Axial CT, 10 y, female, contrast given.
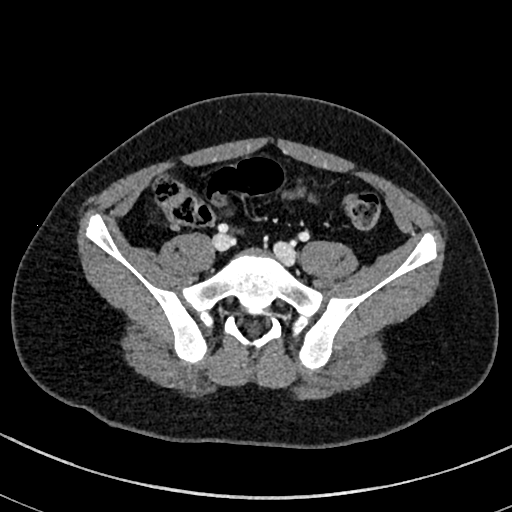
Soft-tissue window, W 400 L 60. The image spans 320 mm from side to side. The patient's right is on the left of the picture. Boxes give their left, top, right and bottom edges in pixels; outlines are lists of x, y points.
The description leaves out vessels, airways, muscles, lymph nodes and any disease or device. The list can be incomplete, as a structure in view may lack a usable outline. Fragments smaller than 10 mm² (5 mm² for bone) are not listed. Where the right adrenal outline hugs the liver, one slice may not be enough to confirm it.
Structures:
- Small intestine: outline (298, 178) (301, 178) (306, 185) (315, 193) (319, 199) (318, 203) (309, 203) (303, 198) (285, 200) (280, 197) (284, 188) (292, 186)
- Large intestine: outline (253, 155) (269, 156) (282, 165) (286, 177) (279, 188) (251, 197) (231, 192) (227, 205) (217, 206) (210, 203) (216, 218) (215, 224) (210, 227) (181, 226) (176, 231) (169, 227) (170, 222) (162, 213) (151, 190) (154, 178) (167, 174) (205, 201) (206, 180) (214, 170); outline (363, 191) (376, 192) (379, 196) (381, 204) (380, 214) (375, 225) (370, 230) (365, 231) (357, 229) (352, 225) (346, 216) (341, 203) (342, 198) (346, 194)
- Bones: outline (96, 214) (100, 216) (112, 241) (125, 260) (154, 287) (173, 292) (176, 295) (195, 322) (205, 342) (206, 350) (201, 359) (190, 362) (178, 355) (174, 346) (173, 330) (153, 294) (129, 268) (86, 235) (90, 218); outline (246, 255) (276, 261) (300, 283) (321, 294) (319, 307) (297, 333) (294, 328) (301, 314) (292, 304) (277, 296) (263, 307) (260, 313) (250, 312) (235, 295) (222, 297) (205, 310) (211, 319) (209, 325) (201, 318) (201, 312) (185, 298) (185, 288) (204, 282) (236, 258); outline (230, 316) (234, 319) (234, 323) (238, 331) (248, 341) (248, 343) (242, 343) (235, 336) (228, 333) (225, 330) (226, 320); outline (272, 318) (275, 318) (280, 325) (279, 337) (272, 338) (259, 347) (256, 346) (253, 342) (261, 338) (272, 328); outline (427, 233) (434, 239) (436, 256) (390, 280) (361, 301) (335, 333) (331, 353) (325, 363) (313, 369) (304, 365) (299, 354) (306, 334) (322, 316) (329, 301) (332, 298) (354, 298) (375, 287) (407, 259)
- Skin surface: outline (245, 92) (275, 92) (316, 98) (371, 118) (405, 144) (455, 200) (483, 254) (493, 283) (499, 317) (497, 348) (491, 367) (467, 396) (401, 431) (335, 449) (178, 443) (150, 439) (110, 427) (91, 414) (54, 398) (26, 372) (12, 336) (12, 289) (28, 245) (60, 196) (93, 165) (161, 116) (200, 100)